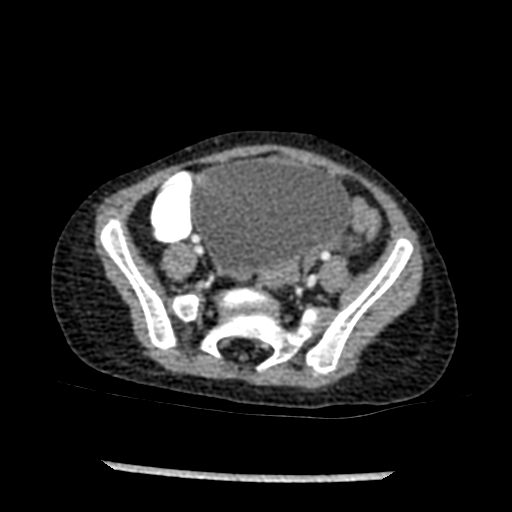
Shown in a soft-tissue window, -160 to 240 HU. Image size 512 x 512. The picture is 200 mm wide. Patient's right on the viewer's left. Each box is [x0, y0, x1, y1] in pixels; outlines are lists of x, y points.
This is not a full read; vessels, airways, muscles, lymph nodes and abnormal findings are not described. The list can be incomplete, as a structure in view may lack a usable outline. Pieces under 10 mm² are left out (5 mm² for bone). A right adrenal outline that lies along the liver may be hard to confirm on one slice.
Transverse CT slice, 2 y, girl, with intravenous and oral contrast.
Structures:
| Label | Position |
|---|---|
| Small intestine | [151, 170, 190, 241] |
| Urinary bladder | outline 270,159 303,164 339,180 349,199 345,226 337,236 303,255 251,270 218,270 192,219 194,181 203,171 215,166 |
| Large intestine | [258, 261, 300, 289]; outline 357,195 363,196 368,204 379,212 381,217 381,224 377,234 369,239 365,239 358,251 346,253 342,250 342,238 350,229 352,201 353,198 |
| Bones | outline 111,220 119,222 133,264 162,303 174,338 173,345 162,348 152,342 146,316 135,289 102,243 101,233; [173, 295, 198, 321]; outline 307,310 312,310 315,314 315,318 306,323 310,327 311,334 288,359 264,369 258,370 257,368 274,354 275,349 271,344 259,338 233,337 231,335 221,337 215,343 219,354 217,357 201,347 202,341 212,330 218,329 238,317 264,316 272,320 285,333 294,332 303,323 303,316; [225, 290, 259, 303]; outline 401,238 406,239 412,247 404,266 393,282 358,318 343,344 334,369 325,373 317,371 312,365 308,364 308,353 320,342 336,317 377,276 391,255 397,241 |
| Skin surface | outline 240,130 303,132 335,142 378,170 420,213 447,269 457,306 457,337 451,358 439,379 424,393 395,405 375,407 260,407 119,383 93,369 72,350 56,318 50,274 56,244 74,211 99,186 125,172 195,142 |